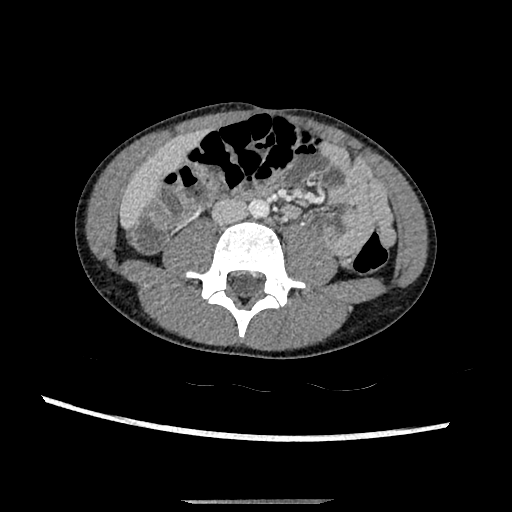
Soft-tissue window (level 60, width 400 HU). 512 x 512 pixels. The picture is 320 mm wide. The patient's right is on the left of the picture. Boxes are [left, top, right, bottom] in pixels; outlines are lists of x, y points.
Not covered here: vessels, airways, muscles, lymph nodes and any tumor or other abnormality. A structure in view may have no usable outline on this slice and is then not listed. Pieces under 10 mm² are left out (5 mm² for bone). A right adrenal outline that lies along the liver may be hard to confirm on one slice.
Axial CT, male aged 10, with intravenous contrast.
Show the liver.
Outline 204,128 210,129 202,134 180,159 159,178 145,206 132,225 125,229 120,222 120,203 126,186 137,169 154,151 168,141 187,132.
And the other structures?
- Small bowel: outline 291,121 345,148 352,160 358,157 370,167 388,197 396,233 391,247 386,248 382,244 375,227 346,269 317,231 279,211 287,202 305,213 322,207 328,199 327,190 317,180 309,179 301,187 281,187 262,199 254,197 255,174 263,161 262,153 255,144 270,132 288,129
- Large bowel: outline 262,112 283,116 289,125 282,131 270,131 254,144 262,161 253,174 251,198 221,198 173,234 156,253 142,255 135,251 127,242 125,233 144,210 162,176 204,134; outline 374,229 376,229 379,234 381,245 389,253 387,261 382,267 371,273 357,273 351,268 352,260
- Bone: outline 244,222 260,224 275,234 281,247 286,275 305,286 291,287 282,306 265,308 254,314 241,337 233,314 227,308 209,303 202,297 202,280 188,277 186,273 206,273 211,267 216,245 223,233 with a hole 232,270 259,271 266,277 264,291 268,295 249,311 237,309 223,292 226,275
- Body surface (skin): outline 227,102 267,111 298,108 331,116 373,140 413,180 433,220 435,260 419,297 385,329 342,349 297,359 214,353 183,347 153,335 118,311 95,288 81,263 75,237 78,202 94,171 122,143 149,126 183,112